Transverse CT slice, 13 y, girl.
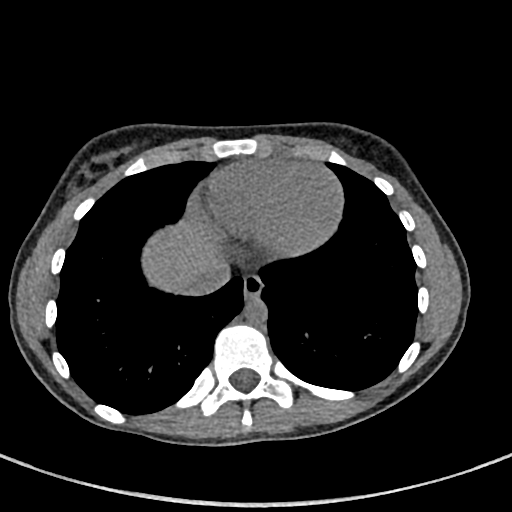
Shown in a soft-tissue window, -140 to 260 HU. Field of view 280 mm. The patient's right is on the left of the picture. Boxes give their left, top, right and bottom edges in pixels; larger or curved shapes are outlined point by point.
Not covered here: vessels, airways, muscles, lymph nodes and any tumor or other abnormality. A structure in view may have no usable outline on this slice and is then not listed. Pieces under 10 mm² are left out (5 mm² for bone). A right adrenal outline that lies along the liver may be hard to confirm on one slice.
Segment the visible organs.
Spinal canal: outline (241, 368) (250, 368) (260, 374) (259, 381) (247, 393) (237, 389) (230, 380) (231, 375)
Right lung: outline (183, 162) (206, 162) (212, 167) (189, 189) (179, 216) (174, 221) (162, 223) (145, 238) (137, 258) (143, 281) (148, 288) (162, 294) (198, 298) (217, 292) (233, 278) (240, 278) (243, 304) (216, 333) (211, 358) (176, 401) (150, 413) (127, 413) (91, 397) (72, 376) (70, 366) (58, 348) (56, 319) (60, 273) (66, 251) (78, 234) (80, 221) (109, 190) (129, 176)
Left lung: outline (331, 164) (344, 166) (366, 178) (385, 195) (405, 230) (405, 240) (415, 263) (413, 279) (417, 289) (417, 315) (411, 342) (387, 375) (372, 385) (353, 390) (310, 383) (295, 375) (282, 362) (270, 342) (270, 312) (262, 298) (266, 286) (260, 276) (262, 268) (309, 254) (323, 246) (340, 229) (346, 195) (340, 178) (330, 168)
Heart: outline (258, 157) (310, 160) (325, 166) (336, 177) (343, 191) (343, 210) (336, 228) (322, 244) (281, 259) (255, 257) (225, 242) (207, 216) (187, 210) (193, 188) (217, 168) (232, 160)
Esophagus: outline (245, 273) (254, 274) (262, 283) (259, 293) (248, 299) (245, 297) (244, 289) (243, 276)
Right breast: outline (150, 136) (159, 137) (121, 155) (115, 160) (116, 166) (112, 170) (98, 176) (68, 198) (63, 198) (63, 192) (68, 180) (77, 167) (86, 158) (115, 146)
Left breast: outline (337, 133) (356, 136) (378, 146) (388, 155) (391, 161) (391, 169) (382, 167) (369, 159) (340, 148) (334, 144) (329, 138) (331, 135)
Liver: outline (187, 216) (198, 216) (209, 223) (219, 240) (221, 253) (216, 262) (201, 273) (185, 293) (174, 294) (159, 289) (148, 281) (143, 253) (155, 232)
Bones: left=45, top=300, right=56, bottom=326; left=51, top=249, right=64, bottom=273; left=53, top=352, right=68, bottom=377; left=74, top=199, right=93, bottom=219; left=95, top=405, right=123, bottom=423; left=125, top=158, right=146, bottom=175; outline (234, 326) (253, 328) (263, 336) (267, 353) (271, 358) (268, 373) (274, 380) (281, 380) (289, 386) (292, 399) (289, 407) (282, 407) (267, 396) (229, 399) (209, 415) (204, 414) (201, 401) (187, 407) (177, 405) (206, 368) (211, 372) (214, 382) (207, 393) (213, 393) (219, 383) (214, 368) (216, 341) (223, 330) with a hole (240, 367) (250, 367) (261, 376) (257, 386) (246, 395) (234, 389) (227, 380) (228, 376); outline (235, 140) (253, 140) (256, 143) (255, 149) (251, 153) (231, 153) (221, 157) (215, 152) (214, 145) (216, 143); left=242, top=410, right=251, bottom=426; outline (278, 362) (292, 375) (303, 382) (322, 388) (350, 392) (352, 396) (341, 400) (330, 400) (320, 397) (314, 394) (306, 387) (297, 384) (287, 378) (279, 376) (274, 370); left=329, top=152, right=345, bottom=164; left=374, top=178, right=393, bottom=194; left=399, top=342, right=419, bottom=371; left=400, top=211, right=414, bottom=230; left=412, top=245, right=426, bottom=267; left=418, top=288, right=428, bottom=312
Skin surface: outline (310, 121) (355, 126) (393, 146) (413, 169) (456, 239) (467, 266) (469, 304) (460, 337) (442, 365) (401, 401) (343, 429) (300, 439) (225, 446) (176, 445) (100, 427) (69, 409) (48, 391) (31, 371) (16, 344) (9, 319) (8, 292) (18, 250) (56, 181) (75, 154) (108, 130) (138, 123) (231, 126)